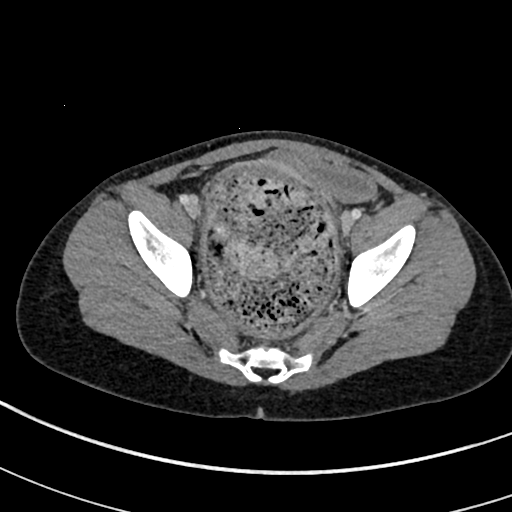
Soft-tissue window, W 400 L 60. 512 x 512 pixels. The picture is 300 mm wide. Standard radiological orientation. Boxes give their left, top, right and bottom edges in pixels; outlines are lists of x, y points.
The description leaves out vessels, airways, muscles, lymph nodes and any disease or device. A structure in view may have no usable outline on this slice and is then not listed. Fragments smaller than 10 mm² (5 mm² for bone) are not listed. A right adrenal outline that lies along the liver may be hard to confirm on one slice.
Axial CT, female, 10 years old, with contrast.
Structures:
Rectum: outline (242, 164) (268, 166) (303, 182) (325, 199) (335, 218) (341, 256) (337, 289) (321, 314) (306, 329) (287, 339) (265, 341) (237, 332) (214, 309) (204, 289) (200, 267) (200, 230) (206, 191) (222, 170). Urinary bladder at outline (279, 148) (361, 170) (374, 180) (377, 187) (376, 192) (373, 197) (364, 202) (342, 203) (287, 161) (269, 155) (271, 151). The skeleton is at outline (133, 211) (141, 212) (158, 230) (187, 251) (191, 262) (192, 277) (186, 295) (176, 295) (143, 260) (130, 233) (128, 217); outline (258, 348) (262, 348) (265, 351) (274, 348) (283, 352) (286, 355) (282, 362) (288, 371) (300, 366) (294, 360) (308, 354) (311, 356) (311, 363) (306, 370) (293, 373) (284, 380) (275, 383) (270, 381) (269, 378) (278, 375) (282, 370) (279, 367) (269, 366) (271, 363) (269, 361) (260, 360) (259, 365) (251, 365) (250, 369) (261, 379) (258, 381) (252, 381) (248, 379) (237, 367) (229, 363) (222, 362) (219, 354) (220, 351) (224, 349) (231, 354) (241, 355) (236, 359) (236, 361) (244, 366) (250, 358) (247, 352) (251, 349); outline (407, 225) (413, 227) (415, 235) (412, 247) (402, 266) (366, 302) (360, 306) (353, 306) (348, 296) (348, 281) (352, 262) (358, 255) (383, 243). The outer skin contour is at outline (253, 130) (295, 131) (339, 142) (417, 178) (442, 195) (484, 238) (510, 276) (510, 362) (480, 387) (446, 401) (357, 419) (284, 422) (204, 418) (140, 405) (68, 379) (33, 359) (18, 334) (17, 297) (30, 259) (57, 221) (98, 184) (125, 168) (211, 138).